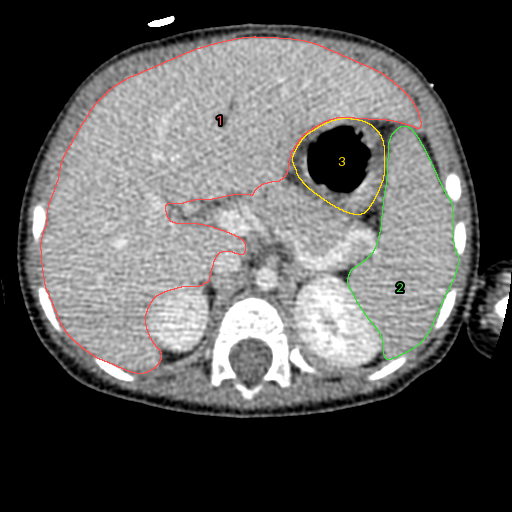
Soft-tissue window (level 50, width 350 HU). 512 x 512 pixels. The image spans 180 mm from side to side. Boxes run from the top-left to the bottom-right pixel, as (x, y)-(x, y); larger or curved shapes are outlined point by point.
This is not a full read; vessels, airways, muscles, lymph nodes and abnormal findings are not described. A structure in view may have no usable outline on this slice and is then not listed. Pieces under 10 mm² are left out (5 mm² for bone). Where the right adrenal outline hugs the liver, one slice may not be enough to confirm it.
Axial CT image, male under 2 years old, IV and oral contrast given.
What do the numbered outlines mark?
1: liver
2: spleen
3: stomach
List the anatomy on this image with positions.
| Label | Position |
|---|---|
| Liver | outline (254, 36) (312, 42) (381, 72) (409, 96) (418, 111) (421, 125) (416, 128) (385, 119) (330, 119) (302, 136) (291, 152) (287, 173) (279, 181) (262, 184) (252, 195) (233, 194) (168, 203) (165, 210) (171, 221) (204, 224) (234, 234) (244, 241) (245, 251) (243, 254) (220, 252) (207, 282) (171, 289) (152, 300) (145, 315) (145, 324) (161, 352) (161, 359) (154, 368) (135, 373) (99, 359) (64, 330) (44, 284) (40, 242) (62, 158) (91, 108) (114, 85) (196, 48) |
| Right kidney | outline (181, 288) (200, 288) (204, 291) (208, 299) (208, 317) (199, 343) (189, 351) (175, 353) (164, 349) (154, 340) (147, 325) (147, 314) (157, 297) |
| Spinal canal | outline (247, 339) (260, 339) (264, 341) (270, 347) (272, 353) (269, 369) (262, 378) (253, 382) (239, 379) (235, 375) (228, 361) (228, 352) (230, 348) (237, 342) |
| Pancreas | outline (275, 184) (287, 184) (303, 191) (353, 220) (357, 227) (324, 254) (307, 255) (297, 241) (274, 223) (254, 202) (261, 188) |
| Stomach | outline (340, 118) (371, 124) (383, 140) (383, 180) (373, 202) (361, 214) (343, 211) (314, 193) (298, 177) (292, 162) (297, 145) (307, 133) |
| Left kidney | outline (321, 274) (333, 274) (341, 279) (379, 337) (377, 354) (363, 365) (354, 368) (329, 365) (313, 355) (295, 333) (292, 312) (296, 297) (310, 279) |
| Spleen | outline (400, 126) (408, 126) (417, 135) (451, 201) (458, 265) (424, 339) (405, 353) (386, 359) (380, 334) (357, 303) (347, 278) (350, 270) (363, 261) (376, 245) (387, 177) (388, 142) |
| Bones | (32, 206)-(45, 238); (39, 288)-(59, 329); (96, 359)-(132, 380); outline (248, 298) (263, 300) (276, 311) (283, 325) (280, 332) (286, 337) (288, 354) (297, 348) (304, 362) (313, 371) (303, 370) (288, 355) (288, 384) (282, 386) (275, 379) (265, 379) (272, 365) (272, 349) (261, 338) (249, 335) (239, 339) (229, 349) (228, 361) (235, 376) (223, 378) (217, 385) (212, 383) (213, 351) (223, 319) (234, 304); (370, 357)-(404, 379); (436, 290)-(455, 327); (446, 174)-(460, 200); (454, 222)-(465, 253) |
| Skin surface | outline (246, 23) (313, 25) (370, 38) (406, 58) (435, 89) (455, 126) (473, 182) (481, 237) (479, 270) (497, 260) (510, 262) (507, 304) (510, 312) (494, 338) (490, 355) (486, 357) (473, 347) (467, 328) (462, 325) (447, 355) (389, 397) (317, 414) (230, 418) (170, 411) (102, 393) (76, 380) (45, 348) (30, 321) (20, 291) (16, 241) (26, 181) (55, 118) (93, 70) (131, 46) (165, 34) |